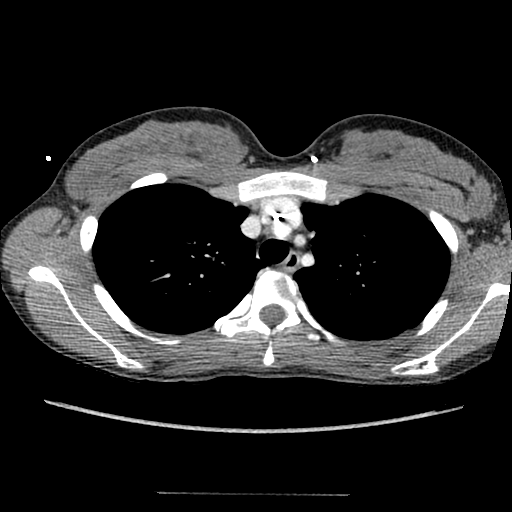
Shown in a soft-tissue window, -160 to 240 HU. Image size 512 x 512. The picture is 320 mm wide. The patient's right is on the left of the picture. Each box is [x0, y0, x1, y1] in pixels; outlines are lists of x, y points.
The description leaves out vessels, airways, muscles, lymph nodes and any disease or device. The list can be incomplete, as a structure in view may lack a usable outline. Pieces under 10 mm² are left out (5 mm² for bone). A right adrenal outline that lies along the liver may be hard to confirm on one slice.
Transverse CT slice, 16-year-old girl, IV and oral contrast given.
On this slice:
The right breast is at outline 178,107 208,108 237,118 253,136 253,152 232,166 208,166 169,156 143,157 109,171 89,199 75,201 66,194 62,186 64,167 85,141 129,118. The right lung is at outline 165,184 196,188 216,200 228,202 234,208 244,208 246,215 238,224 239,231 253,243 254,258 264,264 256,271 247,292 226,313 206,327 185,333 157,331 136,322 116,302 100,277 94,260 94,241 102,215 133,190 with a hole 167,271 172,273 168,278 147,283 147,279. Spinal canal: [260, 304, 285, 324]. Esophagus at [281, 252, 299, 271]. The left lung is at outline 367,194 391,198 416,210 435,229 449,255 447,278 429,310 412,327 405,327 382,339 353,339 327,329 310,310 294,278 299,270 316,264 312,250 316,231 307,227 303,208 308,204 339,206. Left breast: outline 368,114 396,116 426,124 471,150 499,181 504,198 500,215 489,223 472,219 466,197 458,187 423,172 349,168 318,156 314,147 323,132 345,119. The bones are at outline 36,266 43,266 49,268 62,285 70,303 80,317 97,334 111,344 121,354 131,360 136,361 140,364 141,367 121,366 117,362 112,350 81,324 70,309 64,296 57,287 49,282 37,281 30,276 28,272 33,267; [80, 216, 97, 250]; outline 95,285 100,286 108,293 119,309 126,316 130,324 137,331 145,336 127,330 112,319 96,297 94,291; outline 152,173 162,173 166,177 166,179 160,183 151,183 137,187 131,186 140,178; [159, 340, 177, 344]; outline 267,269 288,276 294,283 296,292 292,295 283,276 274,281 278,293 295,306 295,312 300,320 299,323 275,330 287,317 287,312 281,305 270,303 264,305 258,312 259,319 270,331 267,336 258,331 250,330 248,332 236,332 229,337 222,333 220,329 216,329 215,323 218,319 229,314 248,294 252,295 254,293 256,282 261,273; [238, 172, 326, 201]; [263, 346, 273, 365]; outline 298,300 300,300 304,304 307,312 318,324 320,329 314,327 304,317 297,307; [309, 334, 318, 339]; [324, 332, 332, 339]; outline 494,283 508,285 509,291 506,294 497,295 486,302 480,309 469,328 453,339 435,356 434,364 437,368 435,371 422,373 419,375 404,376 398,374 395,370 392,369 397,365 423,357 448,341 470,320 472,315 483,303 490,286; outline 444,300 447,302 446,308 438,320 426,332 419,334 419,331 423,327 425,317 436,304; outline 432,211 443,217 453,228 458,241 457,249 455,251 453,251 447,244 431,220 430,212. The skin surface is at outline 177,106 203,106 227,112 240,120 268,150 280,155 296,153 336,122 363,114 394,115 423,122 471,149 497,177 510,213 510,299 497,339 485,362 455,379 412,387 364,387 304,377 247,375 227,375 198,383 164,384 115,377 72,361 44,344 24,324 1,291 1,228 47,189 69,156 93,134 135,115.